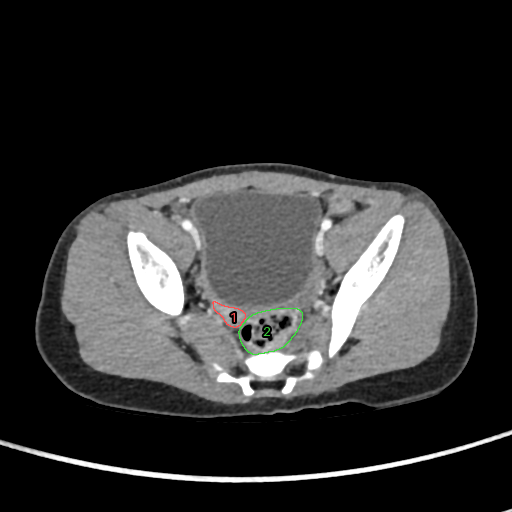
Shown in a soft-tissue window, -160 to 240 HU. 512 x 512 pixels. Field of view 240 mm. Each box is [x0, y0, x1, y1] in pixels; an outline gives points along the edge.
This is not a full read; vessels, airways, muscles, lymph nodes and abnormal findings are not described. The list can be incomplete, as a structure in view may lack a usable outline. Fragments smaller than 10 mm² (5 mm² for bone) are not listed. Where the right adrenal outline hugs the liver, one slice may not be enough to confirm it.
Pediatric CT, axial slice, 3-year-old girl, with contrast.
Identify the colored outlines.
1: uterus and cervix
2: rectum
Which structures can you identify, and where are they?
- Small intestine: [171, 203, 186, 213]
- Large intestine: [328, 193, 354, 216]
- Urinary bladder: outline 240,190 304,194 320,204 320,218 314,235 312,278 297,297 286,303 264,307 231,306 214,299 206,288 201,272 203,244 192,215 193,203 207,194
- Rectum: [238, 308, 302, 354]
- Uterus and cervix: outline 213,301 225,306 234,307 242,310 245,313 245,318 241,324 236,327 226,324 223,318 214,310 212,303
- Bones: outline 130,232 141,232 175,265 183,289 183,304 178,314 172,315 158,309 140,289 129,256 127,237; [217, 372, 253, 395]; [246, 352, 294, 377]; [282, 378, 296, 393]; [303, 351, 321, 369]; outline 396,215 403,218 403,225 391,264 377,287 360,306 349,334 330,356 332,307 342,280 382,228
- Skin surface: outline 263,162 304,166 362,180 399,182 417,188 434,202 463,246 475,284 475,338 469,358 458,376 435,395 392,407 339,405 279,415 201,421 113,411 66,387 43,360 35,333 46,269 60,236 70,222 94,202 117,192 206,168